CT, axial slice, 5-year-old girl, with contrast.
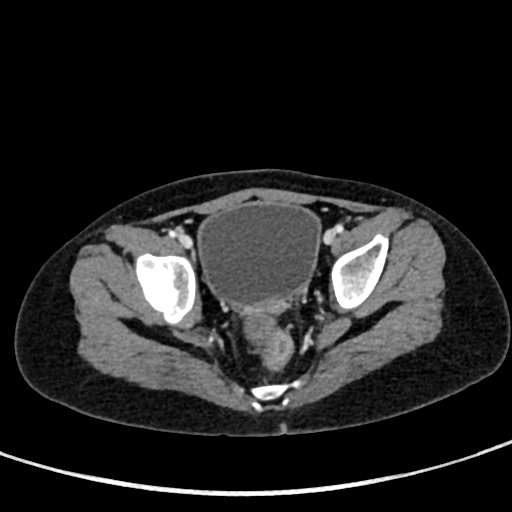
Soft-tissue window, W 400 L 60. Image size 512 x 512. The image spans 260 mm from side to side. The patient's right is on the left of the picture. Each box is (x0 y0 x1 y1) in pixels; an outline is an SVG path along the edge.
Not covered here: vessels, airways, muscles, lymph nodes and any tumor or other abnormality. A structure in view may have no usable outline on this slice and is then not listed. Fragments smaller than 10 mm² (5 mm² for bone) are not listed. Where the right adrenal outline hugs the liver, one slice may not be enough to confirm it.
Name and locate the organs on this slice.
Large intestine: (242 313 276 345); 2.2 cm². Urinary bladder: outline M256 201L302 207L319 218L315 262L306 284L290 295L257 305L232 303L218 297L210 287L200 256L198 230L210 215Z; 26.9 cm². Rectum: outline M277 326L287 334L293 343L294 351L287 363L281 369L274 371L264 364L262 357L257 349L259 347L264 346L268 342Z; 2.6 cm². The uterus and cervix are at outline M290 296H292L290 306L279 315L264 312H252L241 316L239 315L237 310L239 306H264Z; 1.4 cm². The bones are at outline M144 254L184 258L192 269L195 282L193 303L190 309L175 323L166 320L164 313L155 309L144 295L136 273L137 260Z; (252 385 287 399); outline M377 234L386 238L388 242L386 256L379 277L373 289L362 302L354 307L345 308L340 305L335 295L332 282L333 267L343 255L369 243Z. Skin surface at outline M253 168L290 169L376 184L405 194L446 218L474 244L510 302V354L485 379L410 413L350 429L276 438L199 437L118 425L58 405L28 384L15 357L16 319L34 276L60 246L103 213L142 192L190 176Z.